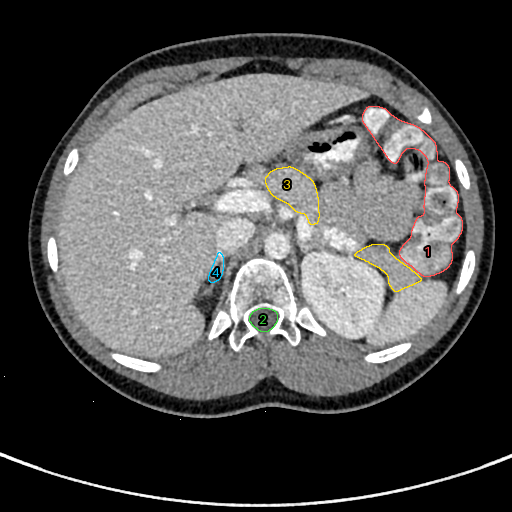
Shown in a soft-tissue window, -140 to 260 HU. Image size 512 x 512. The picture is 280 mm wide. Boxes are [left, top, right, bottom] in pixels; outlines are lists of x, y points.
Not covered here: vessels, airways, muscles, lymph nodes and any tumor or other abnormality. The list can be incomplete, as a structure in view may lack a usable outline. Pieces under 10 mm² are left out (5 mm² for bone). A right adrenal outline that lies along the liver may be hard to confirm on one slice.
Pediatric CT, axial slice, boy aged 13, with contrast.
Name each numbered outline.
1: large intestine
2: spinal canal
3: pancreas
4: right adrenal gland
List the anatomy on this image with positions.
| Structure | Location |
|---|---|
| Spinal canal | [249, 308, 277, 331] |
| Liver | outline 254,73 278,73 341,83 361,88 371,95 300,130 263,160 243,163 232,176 197,203 200,209 225,218 215,237 212,258 193,298 204,325 200,337 192,345 163,358 130,355 105,345 79,318 68,297 61,272 59,219 72,176 96,141 137,108 177,92 |
| Spleen | outline 427,280 443,280 447,284 443,303 434,316 419,330 401,341 387,345 368,344 366,335 392,298 399,292 |
| Stomach | outline 347,125 359,126 365,131 368,147 364,157 344,173 332,177 314,177 296,167 284,155 286,146 307,132 329,130 |
| Pancreas | outline 288,166 299,170 313,181 318,197 319,217 317,223 310,224 303,213 295,211 287,203 273,196 268,190 265,183 265,177 268,173 276,168; outline 371,244 386,245 389,248 389,251 397,259 414,271 421,278 421,280 398,291 394,291 388,283 387,275 382,270 354,255 357,251 |
| Small intestine | outline 407,150 419,152 425,159 425,167 421,177 421,207 413,217 406,236 399,242 368,241 350,249 335,248 323,241 318,235 320,184 347,178 362,163 373,159 379,160 389,175 402,178 402,159 |
| Large intestine | outline 368,106 385,108 398,119 423,130 435,142 437,159 449,167 448,181 458,194 456,212 461,217 462,230 451,245 451,263 439,273 423,276 399,255 400,248 411,235 416,218 424,212 427,159 419,150 407,148 396,163 391,162 362,121 362,114 |
| Right adrenal gland | [208, 252, 223, 282] |
| Left kidney | outline 309,252 328,252 353,258 372,268 383,279 385,291 381,312 361,337 350,339 341,336 324,324 309,306 301,286 301,261 |
| Bones | [47, 238, 57, 271]; [64, 149, 78, 174]; outline 116,353 155,363 159,366 159,368 156,371 141,371 125,366 116,361 112,357 112,355; outline 259,258 271,261 283,270 296,305 295,315 306,307 325,335 320,335 294,320 293,324 299,330 299,341 293,345 283,334 270,333 280,315 277,310 262,305 252,310 247,318 257,333 246,338 238,350 230,344 229,337 237,325 231,318 227,327 209,339 218,313 223,311 230,314 229,296 238,272 249,261; outline 403,343 410,344 407,350 400,355 386,361 369,362 365,358 371,353 378,352; [418, 108, 431, 123]; [455, 160, 469, 188]; outline 469,251 472,251 474,254 474,268 467,283 463,289 458,293 456,291 457,285 459,282 464,260 |
| Skin surface | outline 242,32 325,34 361,42 384,52 412,72 435,95 465,133 485,171 493,199 495,246 489,279 479,305 453,346 424,375 374,405 343,413 310,413 272,406 224,417 185,417 158,411 117,393 82,365 52,328 36,294 28,257 32,200 50,155 86,103 115,72 143,54 180,42 |